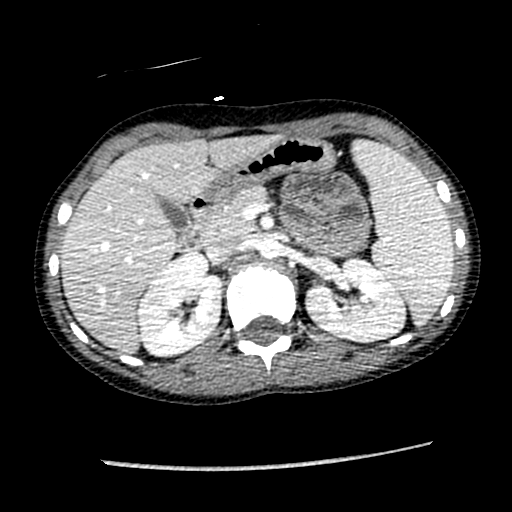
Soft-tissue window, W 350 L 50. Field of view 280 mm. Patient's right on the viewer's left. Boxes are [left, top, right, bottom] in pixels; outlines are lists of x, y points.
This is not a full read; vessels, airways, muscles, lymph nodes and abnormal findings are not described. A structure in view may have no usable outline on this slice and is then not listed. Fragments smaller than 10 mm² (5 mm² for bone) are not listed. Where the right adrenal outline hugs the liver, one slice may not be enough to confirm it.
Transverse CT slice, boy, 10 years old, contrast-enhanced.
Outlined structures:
[{"structure": "vertebral canal", "location": ["[245, 319, 282, 347]"]},
{"structure": "liver", "location": ["outline 272,134 281,137 214,177 184,203 167,196 157,200 159,210 174,233 175,247 171,258 147,281 136,301 137,342 132,349 120,352 94,338 72,313 61,277 62,244 67,224 93,183 120,156 136,148"]},
{"structure": "gallbladder", "location": ["outline 162,199 168,199 174,202 186,212 190,221 188,227 185,229 178,230 172,225 159,204 160,200"]},
{"structure": "spleen", "location": ["outline 358,138 390,146 414,163 435,189 447,215 453,243 450,285 437,311 419,327 415,326 400,292 371,258 376,232 370,190 350,150 352,141"]},
{"structure": "stomach", "location": ["outline 295,136 327,141 336,155 334,166 320,171 295,171 252,184 221,205 202,193 228,172"]},
{"structure": "pancreas", "location": ["outline 260,186 268,190 272,201 267,206 253,212 259,222 255,233 219,256 216,257 208,253 199,240 199,233 204,221 239,194"]},
{"structure": "duodenum", "location": ["outline 197,196 204,197 211,201 214,205 214,208 202,221 198,229 198,248 180,251 177,247 178,238 182,233 190,229 193,225 193,219 189,211 188,204 193,198"]},
{"structure": "small bowel", "location": ["outline 326,172 345,173 357,185 368,205 368,239 356,254 349,257 338,258 308,250 288,233 281,222 279,192 284,178 296,173"]},
{"structure": "right kidney", "location": ["outline 190,252 201,253 208,263 207,272 221,281 219,319 214,330 192,348 171,356 157,356 143,345 138,306 153,278 171,262"]},
{"structure": "left kidney", "location": ["outline 352,257 368,261 403,299 404,324 398,333 372,341 345,340 323,331 311,319 306,307 308,290 333,280 343,264"]},
{"structure": "bone", "location": ["[49, 254, 58, 275]", "[58, 204, 70, 223]", "[71, 324, 87, 342]", "[121, 355, 141, 365]", "outline 258,266 275,270 289,280 293,288 295,308 286,322 269,314 260,314 237,330 227,304 228,286 232,278 241,270", "outline 281,336 288,337 290,339 290,344 285,351 278,351 274,353 268,366 265,364 265,362 259,355 245,354 238,346 238,342 240,341 251,341 257,345 266,347", "[391, 335, 410, 344]", "[437, 181, 450, 201]", "[441, 296, 453, 316]", "[455, 228, 464, 247]"]},
{"structure": "body surface (skin)", "location": ["outline 315,98 357,101 390,113 424,140 463,186 477,225 480,267 471,304 451,337 422,360 366,383 317,393 265,395 224,405 185,405 133,395 104,382 67,354 48,331 40,314 34,287 34,255 40,221 48,201 93,144 122,120 163,105 264,105"]}]